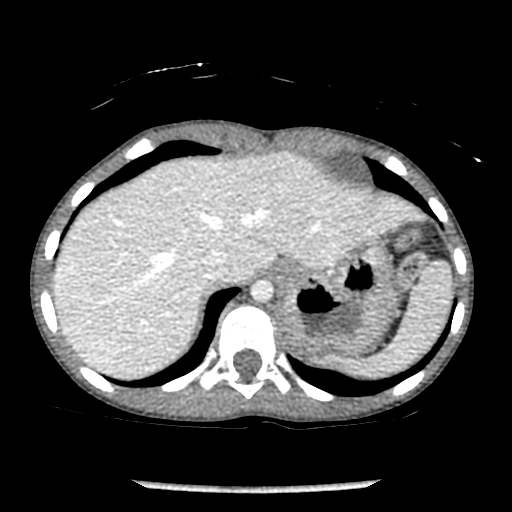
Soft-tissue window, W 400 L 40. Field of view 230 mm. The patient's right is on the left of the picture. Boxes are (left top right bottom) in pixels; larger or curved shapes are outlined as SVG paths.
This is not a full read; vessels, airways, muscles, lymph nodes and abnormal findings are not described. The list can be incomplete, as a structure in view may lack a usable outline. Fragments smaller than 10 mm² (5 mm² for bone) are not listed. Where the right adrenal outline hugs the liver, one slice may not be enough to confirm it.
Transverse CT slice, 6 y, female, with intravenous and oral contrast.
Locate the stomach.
Outline M375 241H382L389 248L400 303L399 313L381 343L372 350L354 355L297 356L290 352L284 345L280 327L287 280L336 266Z; about 20.6 cm² on this slice.
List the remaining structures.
- Liver: outline M280 150H295L351 179L401 196L428 217L371 239L342 262L324 269L303 270L291 257L274 258L247 285L224 287L210 295L201 307L186 350L169 365L153 373L122 379L85 364L64 328L55 287V267L62 244L85 207L147 169L170 160Z; about 93.0 cm² on this slice
- Right lung: outline M182 140L185 142H193L201 146L212 148L214 151L212 153H188L186 155H175L173 157L161 159L131 177L110 185L97 194H92L93 190L97 186L131 162L153 152L163 144H167L169 142H179Z; outline M230 288H233L236 291L221 308L215 321L213 335L201 360L192 369L163 383H157L155 385L139 384L138 383L140 381L155 376L166 370L181 360L192 349L204 328L206 310L210 299L217 292L228 290Z; about 6.4 cm² on this slice
- Spinal canal: (232 347 261 376)
- Esophagus: (271 257 298 284); about 1.0 cm² on this slice
- Left lung: outline M423 360L426 361L422 367L415 372L388 387L365 395H340L327 391L307 381L293 365V361H297L309 368L328 370L357 382H379L387 378H393L403 374L411 370Z; outline M371 160L380 164L385 169L398 176L407 183L421 197L426 204V208L420 206L400 193L391 191L389 189H385L376 184L374 180V174L369 164Z; about 5.2 cm² on this slice
- Spleen: outline M432 262H445L450 267V310L433 342L411 366L381 379H361L335 368L317 367L314 364L319 358H366L386 348L398 329L418 278L425 266Z; about 10.9 cm² on this slice
- Large intestine: (395 229 427 290); about 2.8 cm² on this slice
- Skeleton: (40 292 57 331); (45 231 59 258); (71 183 92 205); (81 368 112 391); (127 139 152 158); outline M206 363V366L201 372L181 389L176 391H167L164 389L163 386L165 384L188 374Z; outline M245 306L260 309L275 328L272 331L275 346L272 362L289 385L284 393L273 380L256 377L262 366V359L255 349L248 347H244L233 355L232 364L238 374L236 383L249 385L262 382L251 397L247 398L227 379L218 380L208 389L200 383L204 373L210 371L220 360L221 333L219 331L224 319L233 310Z; (276 354 287 368); (299 381 331 400); (386 156 405 174); (394 372 423 395); (429 198 447 221); (452 303 464 332); (453 248 466 273)
- Outer skin contour: outline M200 119L226 120L261 128L317 126L352 132L402 154L431 182L466 240L473 267V296L460 340L440 371L418 394L385 411L341 421L300 423L266 418L172 421L115 408L84 390L59 365L38 330L30 300L32 257L48 218L82 176L134 136L155 127Z